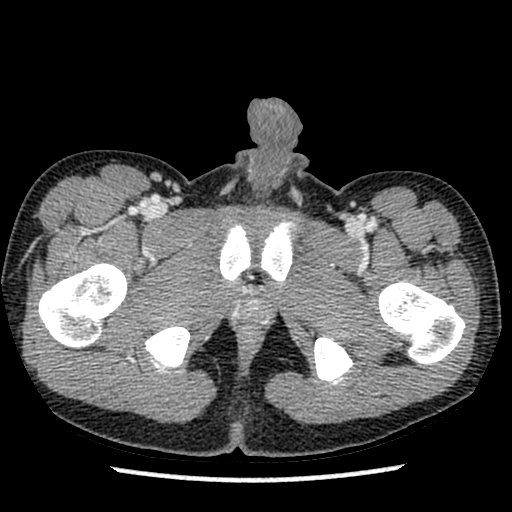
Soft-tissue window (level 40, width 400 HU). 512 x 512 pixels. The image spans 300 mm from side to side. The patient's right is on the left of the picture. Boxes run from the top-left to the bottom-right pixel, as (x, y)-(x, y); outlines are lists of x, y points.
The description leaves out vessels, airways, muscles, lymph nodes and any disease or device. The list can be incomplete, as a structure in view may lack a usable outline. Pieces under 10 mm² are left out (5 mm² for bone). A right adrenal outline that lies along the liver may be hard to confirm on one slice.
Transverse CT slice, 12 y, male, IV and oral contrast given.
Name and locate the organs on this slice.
- Right proximal femur: outline (99, 264) (108, 264) (123, 274) (125, 295) (121, 302) (101, 319) (99, 333) (91, 343) (82, 346) (65, 345) (52, 335) (42, 319) (39, 312) (40, 301) (54, 285); 16.5 cm²
- Left proximal femur: outline (397, 283) (409, 284) (443, 300) (463, 322) (458, 341) (445, 356) (426, 363) (415, 361) (407, 354) (412, 341) (410, 335) (395, 329) (383, 319) (378, 305) (379, 298) (384, 290); 15.0 cm²
- Other bones: (145, 326)-(190, 369); (219, 225)-(250, 280); (261, 222)-(292, 281); (314, 337)-(352, 384)
- Skin surface: outline (261, 98) (281, 100) (295, 112) (300, 123) (299, 147) (313, 173) (322, 181) (340, 186) (375, 172) (421, 172) (450, 185) (469, 204) (489, 242) (501, 309) (497, 339) (477, 383) (452, 407) (402, 431) (366, 445) (307, 457) (267, 459) (241, 453) (208, 458) (184, 457) (127, 447) (74, 427) (56, 414) (34, 383) (14, 339) (1, 298) (1, 259) (24, 197) (51, 165) (72, 154) (89, 150) (146, 154) (188, 176) (207, 172) (230, 160) (247, 145) (250, 139) (248, 110)